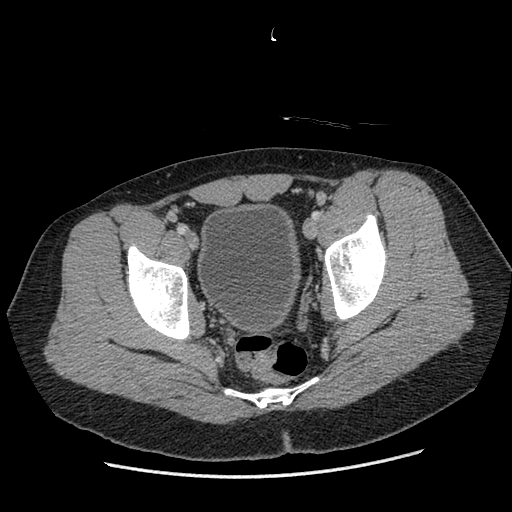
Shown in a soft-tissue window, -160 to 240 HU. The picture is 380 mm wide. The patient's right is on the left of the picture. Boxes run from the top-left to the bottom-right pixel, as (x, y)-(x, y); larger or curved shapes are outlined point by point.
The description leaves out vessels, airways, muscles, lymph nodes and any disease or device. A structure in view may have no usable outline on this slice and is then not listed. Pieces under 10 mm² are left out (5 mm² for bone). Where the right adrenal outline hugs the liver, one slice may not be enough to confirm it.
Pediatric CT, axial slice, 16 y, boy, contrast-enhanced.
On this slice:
The urinary bladder is at outline (261, 205) (279, 208) (290, 223) (297, 258) (297, 278) (283, 316) (266, 329) (253, 330) (235, 324) (215, 306) (202, 283) (199, 264) (204, 227) (212, 215) (222, 210). Rectum: outline (251, 333) (275, 333) (303, 343) (309, 351) (310, 359) (306, 373) (286, 383) (270, 384) (261, 382) (238, 370) (234, 361) (236, 342) (240, 337). Skeleton at outline (131, 246) (135, 246) (151, 260) (174, 265) (183, 270) (187, 282) (189, 324) (188, 334) (184, 338) (168, 336) (153, 328) (144, 320) (135, 306) (129, 288) (128, 250); outline (313, 378) (318, 379) (299, 391) (286, 405) (284, 405) (281, 401) (271, 401) (261, 408) (250, 399) (237, 395) (227, 394) (225, 392) (225, 390) (229, 389) (242, 394) (258, 394) (267, 389) (287, 389) (300, 386) (306, 382) (309, 382); outline (369, 215) (375, 218) (383, 246) (384, 271) (373, 299) (355, 315) (343, 319) (336, 313) (334, 307) (325, 253) (334, 242) (356, 232). The outer skin contour is at outline (254, 148) (333, 150) (421, 164) (440, 171) (458, 186) (511, 265) (510, 293) (499, 332) (474, 387) (439, 413) (384, 441) (319, 455) (284, 455) (245, 463) (189, 463) (136, 451) (64, 421) (50, 407) (32, 379) (8, 316) (26, 264) (41, 235) (63, 214) (123, 182) (185, 160).